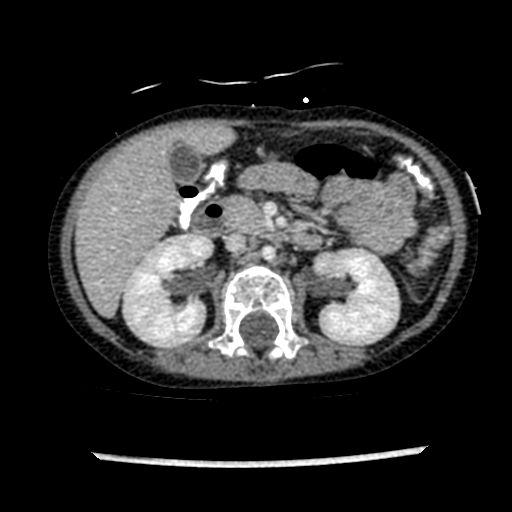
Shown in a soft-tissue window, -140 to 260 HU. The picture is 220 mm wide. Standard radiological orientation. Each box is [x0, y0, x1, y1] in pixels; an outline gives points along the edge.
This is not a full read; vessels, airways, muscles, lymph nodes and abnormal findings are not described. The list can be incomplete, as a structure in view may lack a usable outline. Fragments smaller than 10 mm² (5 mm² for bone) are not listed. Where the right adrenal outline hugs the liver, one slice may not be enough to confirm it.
Axial CT image, boy aged 2, with intravenous contrast.
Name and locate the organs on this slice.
- Liver: outline 185,124 223,125 235,130 238,137 228,147 209,155 202,155 184,141 178,141 168,149 164,161 176,194 173,219 125,276 115,314 104,317 84,289 76,260 75,232 82,204 98,174 113,157 158,130
- Right kidney: outline 181,233 207,236 213,241 214,250 205,259 166,273 161,283 165,295 176,306 201,301 206,308 206,318 192,340 174,347 159,348 139,339 129,329 122,312 122,297 129,273 147,250 156,242
- Gallbladder: outline 179,143 189,145 200,155 202,159 203,166 201,173 192,182 177,181 172,177 168,171 166,155 171,148
- Large intestine: outline 219,158 226,158 231,164 229,180 226,187 203,202 196,209 191,224 187,230 180,229 176,224 178,207 177,186 181,183 198,182 210,166; outline 321,142 341,144 365,155 376,163 378,167 376,176 372,179 357,176 351,177 341,168 335,174 328,175 319,181 314,175 294,164 294,155 300,148; outline 397,151 406,151 413,155 432,176 437,186 438,195 435,201 430,205 423,207 418,205 416,185 410,176 405,171 397,167 392,160 392,155; outline 440,224 447,224 450,226 450,242 439,252 437,258 424,275 420,277 412,276 406,271 406,265 416,257 425,232 430,227
- Duodenum: outline 225,197 229,207 229,214 225,225 229,231 214,237 211,237 206,233 194,232 192,230 192,223 198,209 209,201 218,201; [291, 232, 322, 246]
- Pancreas: outline 230,194 245,196 255,202 265,220 266,226 265,230 262,233 234,231 228,227 227,223 230,217 230,204 228,198
- Small intestine: outline 268,160 290,162 298,169 313,177 319,186 314,198 310,201 303,201 288,195 284,191 267,192 263,188 241,189 236,185 238,175 246,167; outline 395,171 407,176 415,188 413,216 418,228 415,236 405,239 396,252 380,255 372,248 350,240 349,231 336,219 338,210 345,202 326,207 322,189 337,175 353,180 385,181
- Spinal canal: outline 253,314 265,314 272,317 275,320 275,336 270,342 265,345 253,345 246,341 241,334 242,321 247,316
- Left kidney: outline 348,247 372,251 392,276 400,296 401,312 394,328 384,338 361,347 332,341 319,330 317,322 320,309 328,302 342,304 356,283 345,272 320,277 313,270 313,259 320,252
- Skeleton: outline 253,267 264,268 278,275 289,293 291,329 300,338 307,340 307,343 291,358 283,353 278,357 270,355 277,347 274,342 279,327 275,318 262,309 253,309 240,320 238,333 246,351 244,355 237,355 235,352 231,355 224,354 208,346 211,339 217,338 226,330 224,302 229,283 238,273
- Outer skin contour: outline 205,103 287,107 350,105 365,108 407,126 451,158 469,177 475,189 479,207 479,239 471,283 448,324 417,352 381,372 350,381 298,386 168,389 128,375 89,346 62,314 50,281 47,244 58,197 74,171 113,137 164,112